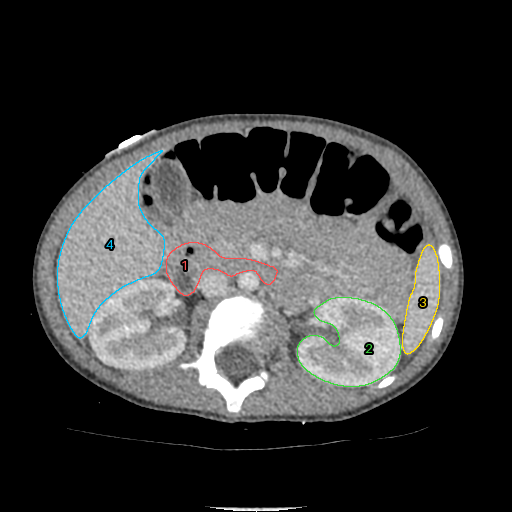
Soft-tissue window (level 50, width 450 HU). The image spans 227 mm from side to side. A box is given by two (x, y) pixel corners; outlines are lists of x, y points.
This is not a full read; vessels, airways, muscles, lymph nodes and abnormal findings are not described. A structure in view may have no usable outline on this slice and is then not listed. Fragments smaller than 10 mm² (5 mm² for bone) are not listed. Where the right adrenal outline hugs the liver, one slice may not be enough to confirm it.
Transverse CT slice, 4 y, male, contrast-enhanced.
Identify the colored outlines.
1: duodenum
2: left kidney
3: spleen
4: liver
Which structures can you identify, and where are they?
The liver is at outline (160, 150) (139, 178) (138, 204) (147, 221) (163, 236) (161, 265) (155, 273) (123, 286) (107, 298) (94, 313) (86, 333) (79, 338) (66, 320) (58, 294) (57, 266) (66, 234) (81, 210) (106, 185) (139, 160). Gallbladder: outline (162, 161) (171, 161) (176, 163) (181, 168) (188, 184) (187, 199) (183, 207) (178, 211) (169, 211) (163, 208) (156, 200) (154, 194) (153, 172) (155, 167). The spleen is at outline (428, 244) (433, 247) (437, 256) (439, 270) (438, 304) (423, 339) (413, 351) (407, 354) (402, 347) (406, 309) (414, 287) (418, 260) (423, 248). Pancreas: (211, 241)-(249, 256). Duodenum at outline (188, 242) (205, 244) (225, 258) (246, 258) (273, 266) (277, 270) (275, 278) (270, 284) (266, 284) (253, 270) (230, 276) (217, 269) (208, 268) (202, 272) (194, 291) (188, 295) (183, 295) (172, 284) (166, 273) (166, 259) (172, 250). The small intestine is at outline (269, 195) (299, 202) (317, 217) (365, 219) (380, 242) (410, 257) (413, 277) (403, 320) (398, 322) (379, 304) (353, 295) (315, 297) (295, 312) (279, 306) (271, 288) (281, 268) (295, 268) (304, 260) (306, 254) (300, 249) (282, 249) (270, 241) (246, 244) (219, 238) (209, 242) (187, 240) (173, 247) (166, 246) (167, 237) (176, 231) (180, 215) (190, 203) (237, 206) (251, 204). Large intestine at outline (150, 166) (151, 188) (153, 197) (156, 203) (162, 209) (175, 217) (175, 227) (170, 234) (164, 234) (159, 231) (147, 218) (140, 205) (141, 179) (145, 171); outline (260, 124) (322, 134) (372, 154) (411, 200) (425, 223) (427, 241) (416, 254) (410, 255) (382, 241) (366, 216) (318, 215) (303, 202) (279, 194) (261, 195) (253, 201) (235, 204) (192, 201) (190, 185) (182, 167) (176, 161) (160, 157) (169, 146) (185, 138). The right kidney is at outline (149, 279) (169, 284) (175, 294) (166, 306) (146, 308) (138, 314) (149, 320) (151, 330) (170, 326) (179, 328) (185, 334) (185, 346) (173, 359) (153, 367) (123, 369) (111, 366) (97, 356) (90, 343) (93, 320) (100, 308) (117, 292). Left kidney: outline (335, 297) (371, 302) (384, 310) (395, 324) (400, 344) (398, 361) (392, 370) (371, 383) (359, 386) (333, 384) (311, 374) (298, 360) (297, 346) (306, 336) (321, 336) (334, 346) (339, 342) (336, 329) (319, 320) (313, 312) (317, 306). The bones are at outline (240, 296) (247, 298) (253, 304) (261, 305) (263, 309) (261, 321) (253, 328) (255, 332) (252, 337) (236, 339) (220, 346) (214, 354) (215, 367) (217, 372) (236, 389) (245, 380) (259, 376) (262, 372) (267, 375) (267, 378) (262, 388) (254, 390) (244, 398) (239, 410) (231, 411) (228, 410) (226, 400) (219, 391) (199, 382) (199, 371) (196, 367) (184, 368) (181, 365) (195, 362) (202, 354) (205, 331) (216, 306) (226, 298); (378, 376)-(394, 387); (431, 317)-(443, 338); (438, 244)-(450, 268). Skin surface: outline (233, 115) (314, 118) (359, 128) (402, 150) (437, 191) (451, 219) (461, 253) (461, 304) (455, 328) (439, 359) (420, 380) (396, 397) (368, 411) (336, 421) (215, 421) (152, 409) (115, 395) (75, 370) (50, 341) (34, 298) (34, 257) (44, 226) (66, 192) (109, 152) (132, 137) (192, 120).